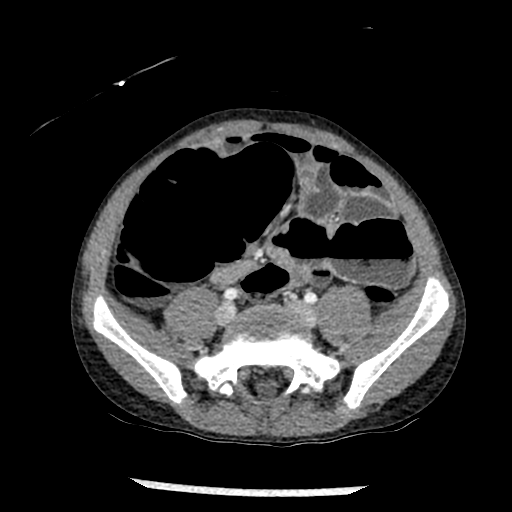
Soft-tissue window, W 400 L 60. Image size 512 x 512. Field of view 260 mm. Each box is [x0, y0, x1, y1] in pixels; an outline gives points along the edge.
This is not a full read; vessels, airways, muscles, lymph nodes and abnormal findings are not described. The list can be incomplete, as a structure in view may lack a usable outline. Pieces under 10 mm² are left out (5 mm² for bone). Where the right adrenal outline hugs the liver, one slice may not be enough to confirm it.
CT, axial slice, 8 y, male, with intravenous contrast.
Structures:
- Small intestine: outline 255,130 280,130 336,149 363,163 385,183 415,249 416,267 408,285 397,288 384,283 351,281 339,277 327,264 298,269 266,254 266,241 295,214 298,206 300,179 296,159 282,144 272,139 249,140 227,153 206,143 219,136; outline 255,243 257,243 258,245 251,255 251,258 255,263 245,273 233,282 228,284 219,285 215,284 210,280 210,276 218,269 243,260 246,257 250,247
- Large intestine: outline 254,141 280,145 296,165 293,195 266,230 241,258 220,265 159,307 142,308 121,298 111,275 114,245 126,206 145,175 164,157 183,146 205,145 222,155 229,155; outline 265,260 272,260 295,271 303,271 315,266 326,266 330,269 332,278 324,289 312,284 302,284 284,289 262,303 250,303 247,300 244,304 238,303 237,284 239,280; [363, 284, 395, 305]
- Skeleton: outline 99,297 103,299 120,327 137,344 147,351 167,360 176,367 185,394 180,401 176,402 171,399 154,377 132,355 95,329 94,304; outline 285,335 296,336 318,353 334,359 339,365 338,371 326,379 319,388 302,383 288,391 294,374 290,367 254,363 243,365 237,370 236,379 228,382 231,387 230,393 224,393 218,388 211,387 195,369 201,358 218,354 227,344 239,337 262,342 276,340; outline 431,278 437,280 445,291 447,308 434,325 411,343 379,375 367,389 359,404 350,407 345,401 345,396 350,389 357,367 388,348 401,335 416,313 426,284
- Outer skin contour: outline 235,108 294,110 330,120 396,170 429,212 459,281 465,308 465,331 461,352 449,380 429,404 411,417 378,431 321,443 253,445 219,442 181,433 127,413 102,393 86,371 74,340 71,298 78,253 92,217 114,183 138,160 192,121 213,112